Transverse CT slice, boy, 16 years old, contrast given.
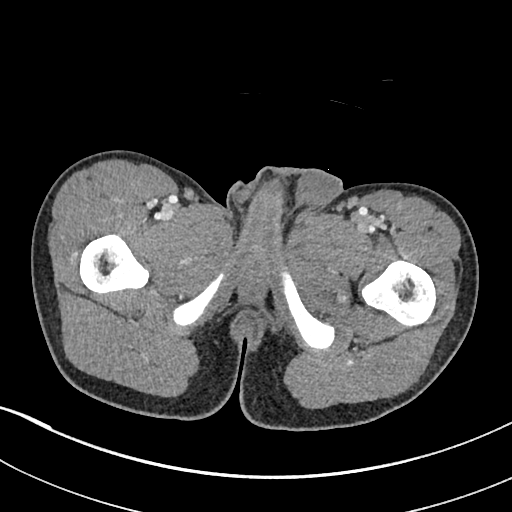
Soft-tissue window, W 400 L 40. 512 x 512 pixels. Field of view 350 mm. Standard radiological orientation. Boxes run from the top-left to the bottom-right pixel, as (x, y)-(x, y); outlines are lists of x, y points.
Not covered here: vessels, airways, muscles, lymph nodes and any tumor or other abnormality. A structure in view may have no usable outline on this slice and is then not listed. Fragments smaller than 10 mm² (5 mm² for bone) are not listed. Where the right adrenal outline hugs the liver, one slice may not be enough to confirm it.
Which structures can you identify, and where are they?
- Gonads (testes): outline (256, 179) (258, 183) (252, 194) (243, 201) (236, 201) (233, 196) (235, 189) (239, 186) (248, 184); outline (308, 168) (318, 169) (336, 176) (341, 181) (341, 190) (327, 201) (315, 206) (305, 207) (298, 204) (294, 197) (295, 182) (298, 175) (303, 170)
- Right proximal femur: outline (111, 234) (119, 236) (135, 259) (148, 270) (149, 276) (143, 286) (109, 292) (95, 292) (81, 280) (79, 268) (82, 251) (91, 241)
- Left proximal femur: outline (398, 259) (406, 260) (424, 270) (431, 278) (435, 289) (433, 310) (425, 321) (417, 325) (403, 325) (385, 310) (366, 303) (362, 295) (362, 289)
- Other bones: outline (219, 276) (221, 278) (217, 288) (196, 319) (184, 325) (177, 323) (174, 319) (174, 311) (180, 306) (197, 297); outline (286, 275) (288, 275) (291, 279) (297, 294) (308, 313) (321, 323) (330, 326) (333, 329) (333, 339) (328, 346) (323, 348) (312, 347) (303, 338) (292, 315) (284, 291) (284, 281)
- Skin surface: outline (112, 150) (137, 152) (154, 158) (184, 173) (217, 199) (223, 198) (234, 185) (274, 166) (322, 170) (349, 186) (401, 182) (436, 192) (462, 216) (477, 255) (477, 299) (463, 341) (443, 370) (415, 398) (377, 419) (349, 427) (316, 431) (262, 427) (249, 420) (233, 399) (199, 419) (164, 419) (124, 411) (82, 393) (58, 369) (40, 325) (30, 269) (32, 235) (42, 203) (58, 177) (79, 160)